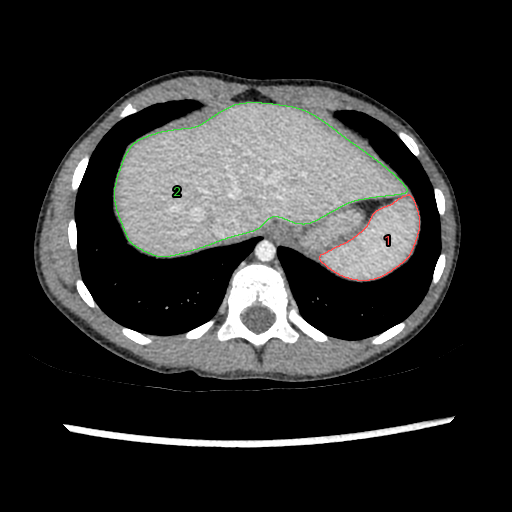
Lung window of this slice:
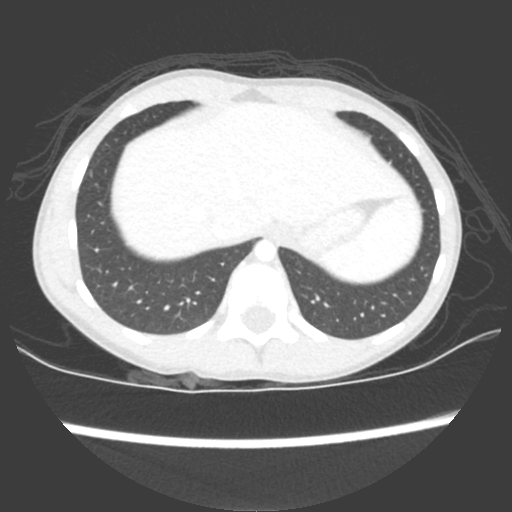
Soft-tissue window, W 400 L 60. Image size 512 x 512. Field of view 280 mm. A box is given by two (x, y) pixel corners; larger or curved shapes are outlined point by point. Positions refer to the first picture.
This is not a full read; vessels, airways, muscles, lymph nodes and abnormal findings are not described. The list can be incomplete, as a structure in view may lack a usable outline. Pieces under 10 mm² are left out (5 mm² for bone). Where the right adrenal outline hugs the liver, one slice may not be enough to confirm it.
Transverse CT slice, girl aged 10, contrast-enhanced.
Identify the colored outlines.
1: spleen
2: liver
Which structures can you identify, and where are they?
The spinal canal is at outline (255, 305) (265, 306) (272, 310) (276, 315) (276, 320) (261, 333) (255, 333) (251, 331) (245, 325) (242, 318) (243, 312) (250, 306). The right lung is at outline (181, 100) (193, 101) (197, 106) (134, 137) (125, 145) (119, 158) (111, 183) (111, 215) (125, 245) (144, 258) (179, 260) (247, 240) (255, 242) (233, 268) (215, 312) (206, 321) (180, 333) (147, 333) (113, 319) (86, 286) (78, 256) (76, 197) (96, 147) (121, 120) (155, 104). Left lung at outline (343, 110) (366, 114) (388, 128) (405, 145) (431, 185) (439, 217) (439, 254) (425, 294) (398, 323) (359, 339) (329, 335) (303, 317) (278, 256) (279, 248) (288, 248) (338, 280) (369, 284) (379, 282) (404, 267) (418, 249) (422, 210) (412, 188) (375, 149) (367, 135) (337, 116). Esophagus at outline (276, 219) (282, 220) (288, 225) (289, 235) (284, 241) (275, 241) (265, 235) (265, 230) (268, 224). The liver is at outline (246, 102) (292, 106) (315, 115) (385, 166) (407, 191) (355, 200) (310, 223) (294, 223) (273, 216) (253, 231) (170, 256) (156, 256) (133, 245) (126, 236) (114, 201) (116, 178) (130, 146) (157, 132) (197, 126) (234, 104). The spleen is at outline (408, 194) (413, 198) (418, 211) (419, 230) (409, 256) (402, 263) (380, 277) (357, 280) (339, 275) (320, 261) (320, 254) (360, 232) (376, 210). Stomach at outline (347, 205) (356, 206) (366, 217) (365, 225) (354, 235) (320, 253) (310, 251) (300, 242) (299, 233) (301, 229) (315, 224). Skeleton at (67, 220)-(76, 248); (71, 157)-(87, 189); (76, 280)-(94, 307); (121, 104)-(135, 116); (122, 328)-(150, 344); (186, 322)-(212, 339); outline (252, 264) (267, 266) (281, 276) (287, 294) (286, 320) (298, 335) (295, 341) (285, 342) (278, 337) (271, 337) (256, 345) (242, 337) (231, 337) (225, 340) (218, 338) (218, 331) (228, 316) (227, 300) (234, 276) (242, 268) with a hole (252, 302) (261, 302) (276, 315) (272, 326) (260, 334) (250, 331) (239, 318) (240, 312); outline (292, 309) (295, 310) (295, 312) (308, 324) (321, 332) (327, 338) (326, 340) (322, 342) (316, 341) (294, 323) (288, 316); (373, 323)-(404, 344); (400, 133)-(418, 155); (433, 255)-(445, 282); (435, 189)-(445, 214). Outer skin contour: outline (184, 70) (207, 70) (246, 78) (303, 78) (335, 82) (375, 100) (418, 136) (443, 171) (453, 192) (459, 218) (459, 244) (447, 289) (430, 319) (414, 336) (375, 363) (333, 379) (302, 383) (211, 379) (188, 373) (157, 372) (132, 363) (91, 339) (53, 304) (36, 272) (34, 239) (44, 197) (60, 162) (74, 143) (125, 94) (154, 78).